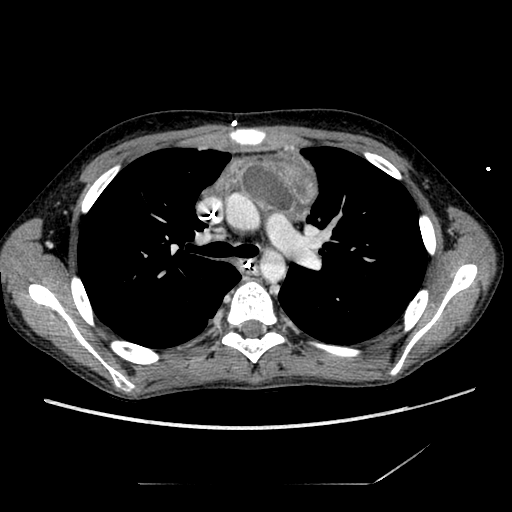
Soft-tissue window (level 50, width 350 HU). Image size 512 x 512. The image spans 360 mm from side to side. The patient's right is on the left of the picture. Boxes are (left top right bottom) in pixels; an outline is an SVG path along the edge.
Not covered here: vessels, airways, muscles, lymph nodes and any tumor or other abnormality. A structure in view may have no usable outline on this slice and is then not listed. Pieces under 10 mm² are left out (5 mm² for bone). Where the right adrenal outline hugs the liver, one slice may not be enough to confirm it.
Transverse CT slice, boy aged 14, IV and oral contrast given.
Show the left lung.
Outline M311 148H338L368 162L396 180L407 191L417 211L419 235L425 250L421 282L392 322L378 333L354 343H331L307 333L292 320L278 298L292 265L319 272L322 269L321 251H327L323 246L327 242L341 243L332 238V231L344 214L345 192L339 209L325 225L320 227L308 218L320 195L318 170L306 154Z with a hole M361 255L377 259L371 264L365 262Z.
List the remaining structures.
Right lung: outline M159 150H213L229 155L219 174L200 191L193 204L195 215L204 227L195 229L192 239L185 241L182 247L172 241L169 254L174 256L179 250L185 251L186 244L198 248L207 245L208 255L194 251L188 253L224 262L232 266L240 277L224 294L213 315L197 334L176 345L149 347L123 337L96 314L78 268V241L84 219L108 185L135 160Z with a hole M150 210L169 222H159L149 214Z with a hole M165 267L168 271L158 280L155 275Z
Thymus: outline M282 152L298 154L310 163L315 171L317 194L303 217L295 219L281 211L263 207L238 190L206 194L205 191L214 184L233 159Z
Esophagus: (236 258 259 278)
Vertebral canal: (242 320 263 336)
Bone: outline M32 284L43 286L54 295L64 311L74 323L81 336L104 362L119 372L133 385V387L129 386L124 390H118L114 387L112 383V375L109 370L80 343L73 334L66 320L55 309L43 304H39L31 298L29 294V287Z; outline M74 278L78 279L81 282L87 296L92 314V324L88 323L82 317L75 305L71 292V283Z; outline M115 167H118L115 174L90 207L86 211H83L82 202L89 189L102 175Z; (111 341 157 364); outline M230 332L239 335L244 340L247 338H256L260 340L267 333L273 332L279 334L284 340L281 343L273 345L268 348L261 354L255 362H253L238 349L226 345L222 342L223 337Z; (228 282 275 325); (231 130 264 143); outline M318 344L348 348L355 350L357 352L354 355L350 356L337 355L319 347L317 345Z; outline M367 153L380 156L389 162L398 171L400 177H394L375 165L366 157L365 155Z; outline M466 264H473L476 267V274L472 282L466 288L458 291L448 300L439 317L409 349L400 368L395 373H392V370L401 359L406 347L412 338L435 315L453 282L456 272L463 265Z; outline M423 290L427 292L426 306L417 321L407 330L405 328L406 310L417 294Z; (420 216 435 253)
Body surface (skin): outline M296 108L354 112L390 127L433 164L495 233L503 253L499 282L480 318L452 347L403 379L380 387L214 389L123 401L84 383L15 331L1 295V235L94 138L125 120L158 111L257 112Z